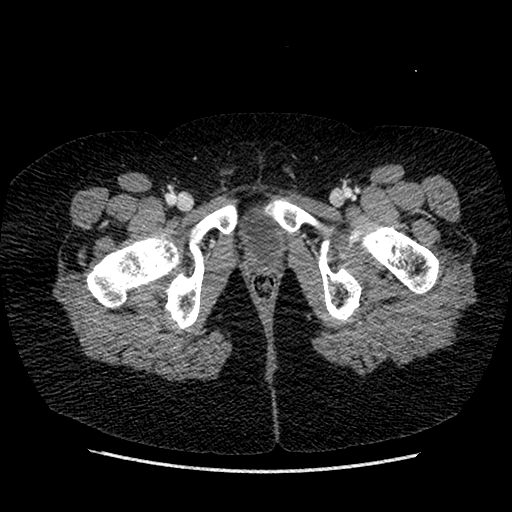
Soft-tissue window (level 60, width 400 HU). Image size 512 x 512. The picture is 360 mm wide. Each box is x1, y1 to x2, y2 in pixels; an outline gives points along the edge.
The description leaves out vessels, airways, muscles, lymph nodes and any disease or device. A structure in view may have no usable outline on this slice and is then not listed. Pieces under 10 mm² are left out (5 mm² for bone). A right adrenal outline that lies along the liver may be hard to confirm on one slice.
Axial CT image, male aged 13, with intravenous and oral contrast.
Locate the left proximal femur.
At x1=350 y1=231 x2=358 y2=242; outline [383, 227, 390, 228, 405, 236, 428, 250, 436, 258, 438, 264, 437, 273, 432, 285, 426, 291, 417, 292, 407, 286, 365, 245, 367, 236].
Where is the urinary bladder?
At x1=238 y1=209 x2=285 y2=265.
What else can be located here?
Right proximal femur: outline [147, 239, 162, 239, 171, 242, 177, 250, 177, 263, 165, 273, 149, 281, 127, 287, 124, 290, 125, 299, 119, 305, 109, 307, 103, 304, 88, 286, 89, 275, 105, 256]
Rectum: x1=251 y1=269 x2=275 y2=304
Other bones: outline [227, 205, 234, 207, 236, 223, 233, 229, 226, 234, 215, 226, 211, 227, 205, 232, 201, 243, 197, 245, 203, 259, 204, 268, 199, 311, 193, 323, 181, 328, 165, 306, 168, 301, 166, 290, 179, 274, 189, 278, 194, 272, 195, 260, 190, 249, 191, 235, 189, 231, 197, 222, 191, 222, 193, 220, 199, 222]; outline [279, 200, 286, 201, 290, 204, 297, 206, 308, 213, 316, 221, 317, 224, 316, 225, 304, 221, 295, 231, 288, 231, 270, 213, 272, 211, 274, 202]; outline [321, 227, 326, 227, 331, 230, 327, 237, 328, 245, 326, 252, 326, 262, 330, 271, 335, 274, 343, 268, 357, 282, 361, 289, 357, 307, 344, 320, 334, 317, 328, 311, 325, 304, 322, 275, 319, 269, 319, 258, 321, 255, 322, 244, 326, 237, 320, 229]
Outer skin contour: outline [238, 112, 308, 114, 336, 120, 357, 130, 383, 125, 441, 128, 467, 136, 486, 149, 510, 217, 510, 294, 487, 363, 466, 400, 450, 418, 402, 439, 341, 451, 312, 454, 274, 449, 260, 455, 222, 457, 165, 451, 112, 437, 58, 413, 43, 397, 20, 354, 1, 294, 1, 217, 15, 177, 45, 153, 82, 136, 117, 130, 163, 136, 199, 118]